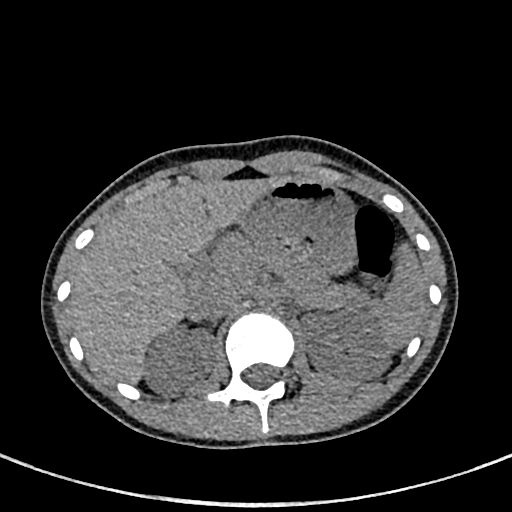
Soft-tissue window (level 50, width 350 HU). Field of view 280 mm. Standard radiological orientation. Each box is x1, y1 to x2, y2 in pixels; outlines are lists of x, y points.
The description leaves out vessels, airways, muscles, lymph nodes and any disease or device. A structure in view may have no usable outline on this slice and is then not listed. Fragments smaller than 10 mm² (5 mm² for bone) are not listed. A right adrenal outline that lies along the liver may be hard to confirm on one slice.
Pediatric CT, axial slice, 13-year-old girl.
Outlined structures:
Liver: outline [240, 180, 263, 180, 269, 185, 204, 243, 170, 264, 183, 289, 186, 311, 177, 322, 147, 341, 138, 383, 112, 381, 86, 353, 71, 310, 72, 282, 93, 235, 124, 209, 167, 188]
Right kidney: outline [179, 324, 185, 324, 189, 329, 211, 330, 215, 340, 214, 357, 209, 375, 193, 384, 182, 396, 172, 399, 154, 392, 149, 387, 143, 376, 143, 367, 153, 340, 162, 332]
Duodenum: outline [200, 251, 203, 251, 207, 254, 209, 259, 209, 267, 198, 279, 195, 285, 194, 295, 200, 311, 200, 319, 199, 321, 194, 322, 190, 320, 187, 314, 189, 301, 185, 286, 175, 271, 173, 265, 178, 260]
Pancreas: outline [231, 233, 241, 235, 252, 245, 262, 246, 311, 267, 327, 282, 368, 290, 383, 302, 381, 321, 378, 322, 372, 312, 362, 304, 326, 309, 309, 307, 292, 296, 274, 274, 246, 259, 240, 260, 235, 269, 230, 271, 216, 267, 211, 261, 213, 248, 223, 236]
Stomach: outline [287, 175, 326, 180, 350, 197, 354, 209, 355, 260, 349, 270, 333, 276, 325, 275, 301, 259, 251, 241, 239, 228, 236, 219, 243, 210, 277, 179]
Spinal canal: x1=241 y1=363 x2=279 y2=389
Left kidney: outline [345, 308, 365, 309, 379, 329, 384, 352, 389, 356, 389, 365, 378, 377, 361, 379, 331, 373, 314, 367, 310, 362, 302, 316, 307, 312, 330, 313]
Large intestine: outline [364, 202, 371, 202, 380, 207, 389, 215, 396, 227, 393, 274, 381, 295, 372, 290, 374, 277, 357, 268, 355, 216, 358, 207]
Small intestine: x1=358 y1=274 x2=373 y2=285
Spleen: outline [403, 242, 411, 245, 420, 262, 425, 281, 427, 303, 413, 337, 402, 349, 390, 353, 386, 346, 382, 326, 388, 297, 396, 274, 397, 255]
Bones: x1=58 y1=282 x2=70 y2=300; x1=70 y1=338 x2=82 y2=359; x1=75 y1=230 x2=93 y2=248; x1=118 y1=383 x2=139 y2=399; outline [250, 314, 264, 314, 276, 319, 291, 334, 293, 340, 293, 350, 283, 366, 256, 362, 239, 373, 239, 378, 245, 384, 258, 391, 283, 382, 282, 396, 268, 402, 266, 413, 268, 429, 265, 432, 262, 430, 260, 409, 253, 401, 231, 398, 226, 404, 208, 398, 209, 394, 220, 392, 230, 384, 232, 367, 226, 352, 226, 340, 230, 328, 240, 318]; x1=384 y1=195 x2=402 y2=211; x1=407 y1=338 x2=419 y2=356; x1=416 y1=234 x2=429 y2=250; x1=429 y1=285 x2=440 y2=303
Skin surface: outline [286, 135, 326, 140, 359, 154, 401, 183, 434, 218, 449, 244, 457, 275, 455, 320, 441, 358, 421, 388, 396, 412, 371, 427, 335, 439, 295, 445, 205, 449, 163, 441, 129, 428, 79, 390, 64, 371, 46, 336, 41, 315, 41, 291, 46, 265, 56, 241, 68, 224, 112, 181, 151, 156, 185, 146]